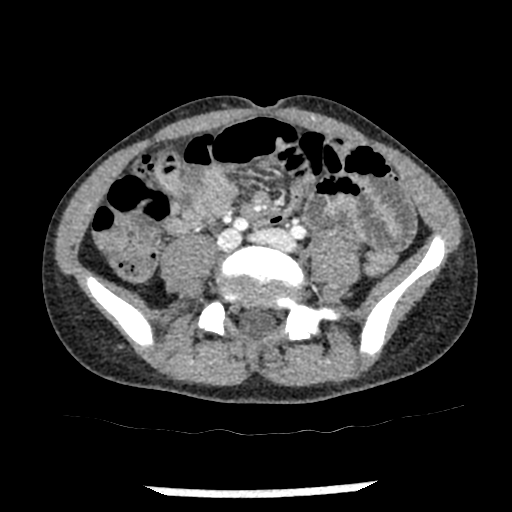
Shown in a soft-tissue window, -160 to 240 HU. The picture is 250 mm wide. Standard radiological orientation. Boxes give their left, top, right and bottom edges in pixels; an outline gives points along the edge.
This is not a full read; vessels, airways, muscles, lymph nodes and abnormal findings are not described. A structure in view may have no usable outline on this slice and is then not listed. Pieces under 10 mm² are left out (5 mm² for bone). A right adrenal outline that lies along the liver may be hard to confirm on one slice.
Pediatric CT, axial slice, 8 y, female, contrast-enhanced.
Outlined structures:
Large intestine: outline (151, 151) (157, 152) (153, 176) (171, 198) (171, 216) (163, 221) (156, 268) (144, 281) (129, 282) (98, 251) (92, 241) (90, 225) (111, 181) (125, 175) (138, 157); outline (305, 131) (318, 132) (326, 137) (322, 148) (323, 169) (319, 178) (305, 195) (297, 212) (290, 220) (276, 226) (252, 229) (250, 224) (253, 221) (263, 219) (272, 212) (283, 211) (290, 200) (291, 182) (308, 173) (309, 162) (298, 147) (299, 138); left=363, top=251, right=398, bottom=278; 23.2 cm²
Small intestine: outline (257, 115) (281, 119) (299, 132) (295, 145) (307, 161) (307, 171) (294, 178) (254, 162) (236, 167) (227, 172) (237, 189) (234, 207) (196, 233) (180, 237) (166, 233) (164, 225) (173, 215) (173, 198) (155, 175) (156, 163) (162, 152) (173, 152) (198, 134); outline (329, 136) (369, 144) (392, 166) (416, 214) (415, 235) (405, 249) (383, 250) (361, 245) (347, 236) (314, 235) (302, 222) (302, 210) (325, 171) (324, 148); 45.1 cm²
Bones: outline (90, 277) (94, 278) (114, 295) (131, 305) (143, 316) (150, 328) (152, 339) (150, 344) (142, 345) (135, 341) (118, 321) (92, 295) (87, 285) (88, 278); left=198, top=302, right=224, bottom=334; left=222, top=246, right=302, bottom=286; outline (283, 297) (289, 298) (296, 304) (305, 306) (313, 310) (318, 311) (324, 308) (331, 310) (336, 315) (336, 317) (332, 319) (322, 317) (317, 322) (316, 331) (314, 333) (311, 333) (309, 337) (301, 339) (291, 339) (285, 330) (290, 308) (287, 306) (280, 306) (277, 302) (279, 298); outline (437, 236) (444, 243) (444, 254) (441, 261) (433, 269) (413, 281) (395, 302) (385, 329) (383, 342) (379, 349) (372, 354) (362, 351) (360, 348) (362, 333) (367, 318) (373, 308) (419, 265) (433, 239)
Skin surface: outline (301, 95) (337, 102) (365, 117) (427, 164) (456, 196) (469, 224) (477, 258) (473, 311) (456, 341) (428, 366) (395, 381) (298, 404) (217, 402) (135, 387) (106, 379) (78, 362) (54, 330) (42, 284) (48, 227) (73, 183) (119, 141) (158, 116) (188, 102) (213, 96) (234, 96) (267, 106)